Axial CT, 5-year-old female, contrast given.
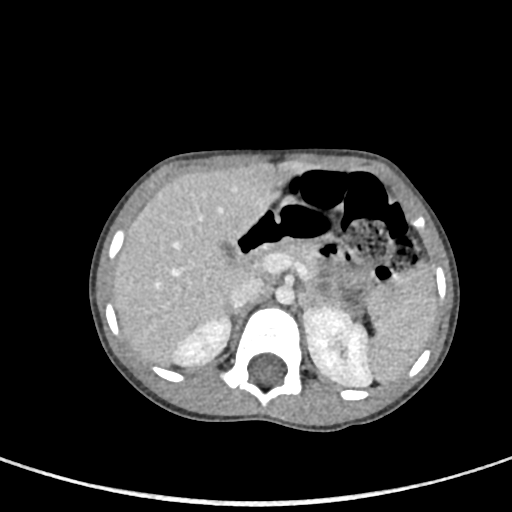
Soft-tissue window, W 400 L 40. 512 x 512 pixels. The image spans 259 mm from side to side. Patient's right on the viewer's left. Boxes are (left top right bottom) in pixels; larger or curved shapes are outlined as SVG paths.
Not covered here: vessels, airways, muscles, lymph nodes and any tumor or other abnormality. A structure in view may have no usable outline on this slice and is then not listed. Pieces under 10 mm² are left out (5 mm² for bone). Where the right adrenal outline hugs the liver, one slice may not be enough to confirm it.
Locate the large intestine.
Outline M313 168H360L379 176L398 200L427 261L378 284L364 263L333 235L336 220L331 212L278 195V189L287 179Z; 22.5 cm².
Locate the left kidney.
Outline M312 306L342 309L363 326L367 335L366 358L372 377L369 385L360 388L340 385L316 367L310 356L304 328V310Z; 10.8 cm².
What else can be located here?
- Liver: outline M290 160L318 165L287 177L274 190L263 209L233 240L224 237L217 240L224 260L239 272H248L252 276L231 288L232 308L204 318L185 333L169 351L168 358L172 364L168 368L160 367L139 354L127 341L118 321L113 302V279L128 231L147 203L162 186L185 174Z; 51.2 cm²
- Right kidney: (170 314 231 367); 5.2 cm²
- Gallbladder: (219 239 238 262)
- Duodenum: outline M267 208H271L273 211L282 240L265 245L256 250L248 259V270L241 271L236 266V261L239 257V251L235 241Z; 3.8 cm²
- Spinal canal: (248 352 285 385)
- Pancreas: outline M283 243H298L305 246L314 256L319 268V274L316 277H311L305 265L298 259L288 253L274 251L266 253L262 258V264L265 270L268 273L273 274L271 279L265 280L254 275L250 269L249 264L252 256L262 248Z; 3.0 cm²
- Stomach: (275 202 333 241); 4.6 cm²
- Small intestine: outline M329 235L343 244L371 275L374 289L367 298V317L364 321H359L346 309L313 290L312 282L321 274V269L315 254L305 243Z; 8.7 cm²
- Spleen: outline M424 266L430 268L436 287V314L431 334L413 362L398 378L379 382L374 376L368 354L374 334L369 311L370 297L379 288Z; 14.9 cm²
- Bones: (106 306 117 332); (110 232 123 255); (155 368 181 381); outline M267 308L285 312L297 326L300 389L297 393H281L263 403L249 391L230 386L224 380V375L235 364L236 353L248 321L256 312Z with a hole M265 351L278 355L288 369L284 382L266 394L247 380L249 360L255 354Z; (342 390 366 399); (410 352 428 374); (436 269 445 295)
- Skin surface: outline M247 148H328L375 154L393 163L407 176L439 220L451 246L458 276L459 306L454 334L443 361L432 377L388 414L333 431H306L266 421L191 419L172 413L148 399L128 382L108 357L92 316L89 278L98 238L112 210L139 177L166 158L195 151Z